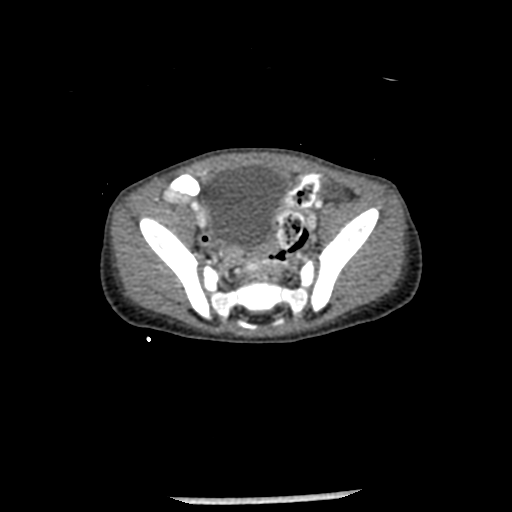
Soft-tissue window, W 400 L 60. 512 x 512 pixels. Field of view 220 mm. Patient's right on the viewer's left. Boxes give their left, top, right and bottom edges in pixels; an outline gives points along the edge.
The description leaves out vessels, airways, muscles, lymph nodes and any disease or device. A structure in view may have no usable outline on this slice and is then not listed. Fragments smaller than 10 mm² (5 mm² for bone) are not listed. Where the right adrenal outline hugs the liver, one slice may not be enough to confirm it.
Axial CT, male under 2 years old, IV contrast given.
Anatomy:
Large intestine: left=162, top=172, right=199, bottom=203; outline (306, 172) (321, 174) (321, 186) (313, 205) (304, 218) (311, 231) (308, 248) (295, 262) (282, 271) (257, 277) (246, 274) (242, 270) (244, 260) (273, 238) (276, 215) (293, 187) (296, 176); about 8.5 cm² on this slice
Small intestine: outline (204, 231) (216, 244) (242, 256) (236, 266) (231, 267) (227, 265) (211, 249) (203, 246) (196, 241) (196, 236); about 1.1 cm² on this slice
Urinary bladder: outline (246, 162) (278, 168) (291, 176) (292, 184) (275, 213) (273, 231) (268, 241) (256, 249) (244, 251) (214, 240) (199, 194) (208, 175); about 11.2 cm² on this slice
Skeleton: outline (144, 218) (152, 219) (169, 230) (195, 258) (197, 262) (197, 277) (208, 304) (208, 317) (199, 313) (192, 306) (179, 278) (146, 241) (140, 229) (140, 222); left=204, top=266, right=218, bottom=291; outline (254, 283) (266, 283) (291, 291) (296, 291) (302, 288) (307, 297) (301, 309) (296, 312) (294, 312) (291, 305) (284, 300) (275, 303) (267, 309) (249, 309) (240, 303) (235, 303) (228, 309) (225, 316) (221, 315) (212, 305) (213, 294) (227, 294); left=240, top=321, right=256, bottom=331; left=300, top=261, right=313, bottom=286; outline (371, 208) (376, 209) (378, 212) (378, 217) (372, 230) (340, 270) (329, 299) (322, 307) (315, 310) (311, 297) (319, 275) (320, 255) (348, 223)
Outer skin contour: outline (226, 148) (295, 150) (378, 176) (393, 185) (411, 215) (421, 246) (421, 275) (413, 294) (394, 311) (372, 321) (285, 343) (194, 339) (146, 329) (121, 317) (108, 302) (100, 279) (104, 226) (113, 202) (131, 184) (159, 170)